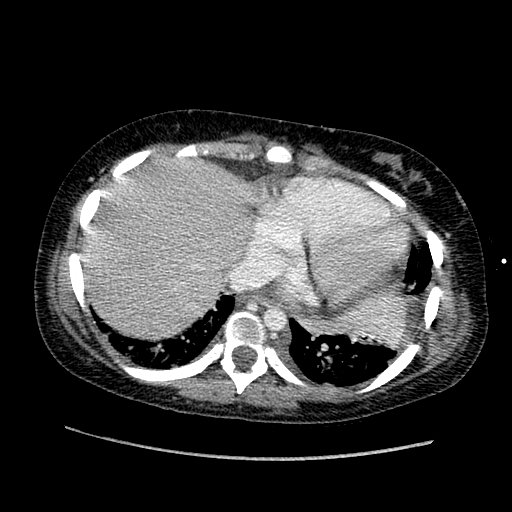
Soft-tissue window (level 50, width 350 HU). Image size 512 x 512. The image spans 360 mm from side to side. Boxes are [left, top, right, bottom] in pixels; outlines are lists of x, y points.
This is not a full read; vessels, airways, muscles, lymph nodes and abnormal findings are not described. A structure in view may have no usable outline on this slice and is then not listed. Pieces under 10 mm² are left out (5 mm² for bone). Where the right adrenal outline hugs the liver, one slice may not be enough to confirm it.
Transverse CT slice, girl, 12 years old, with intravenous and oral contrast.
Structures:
- Vertebral canal: outline 241,345 251,347 254,349 256,353 256,359 254,364 246,369 237,367 232,360 233,350
- Right lung: outline 222,296 233,298 233,308 206,346 185,363 173,364 165,368 143,365 117,348 112,340 114,336 122,336 142,341 159,342 181,336 194,323 214,309; area 15.5 cm²
- Left lung: outline 291,320 296,321 314,336 344,335 352,342 380,344 395,353 381,372 361,383 346,387 316,383 298,369 289,354; outline 422,242 424,242 427,245 431,256 431,278 425,289 421,293 415,294 411,292 410,288 404,281 404,271 412,246; area 27.2 cm²
- Heart: outline 302,175 338,178 362,186 390,204 410,229 407,257 397,273 373,292 332,315 298,313 253,295 237,294 229,284 229,277 244,256 257,214 267,195 280,184; area 90.6 cm²
- Esophagus: [236, 296, 247, 308]
- Right breast: outline 198,109 219,113 225,127 211,135 153,143 126,155 115,154 108,145 108,137 113,132 136,120 164,112; area 15.8 cm²
- Left breast: outline 364,134 403,144 441,169 461,199 463,213 460,219 452,226 444,227 381,181 362,173 354,162 353,149 357,138; area 25.8 cm²
- Liver: outline 175,156 193,156 210,162 255,188 261,198 243,252 229,273 227,286 215,301 175,333 158,338 139,337 109,324 88,301 83,278 83,247 95,215 119,181 146,164; area 116.6 cm²
- Bone: outline 72,254 76,254 80,257 79,262 82,269 83,277 83,305 80,304 76,297 69,276 69,257; outline 95,190 98,190 99,203 94,214 87,224 88,228 86,230 80,224 79,215 86,198; outline 144,151 149,151 149,153 140,163 125,171 117,178 114,176 113,171 122,161 134,154; outline 239,312 247,312 253,319 239,317 233,321 232,324 236,328 234,332 239,335 236,337 243,341 231,352 234,364 233,371 241,378 248,377 251,374 252,366 257,360 257,351 248,343 259,344 263,349 267,347 272,349 284,366 301,383 294,383 282,377 265,356 266,370 238,393 233,380 221,364 224,357 222,350 219,356 200,372 184,378 149,381 135,377 125,369 127,367 156,371 170,370 197,361 216,344 222,344 224,348 227,341 226,326 230,318; [177, 146, 196, 155]; outline 273,147 281,147 285,149 289,154 288,160 283,162 270,160 267,154 268,151; outline 413,344 417,345 418,348 409,363 401,371 385,383 373,389 362,391 391,365 410,345; outline 371,181 382,185 396,194 404,202 405,205 401,207 392,203 370,186 368,183; outline 434,287 437,287 442,293 439,298 436,315 429,326 426,327 426,322 424,318 425,304 432,288; outline 429,231 436,235 443,247 443,259 438,267 436,267 434,264 430,247 427,241 427,233
- Body surface (skin): outline 190,109 234,112 373,134 403,144 437,166 456,188 471,215 485,266 487,332 466,374 445,391 367,419 330,425 292,426 176,413 114,395 66,370 47,348 34,307 36,258 56,192 78,159 114,130 154,114